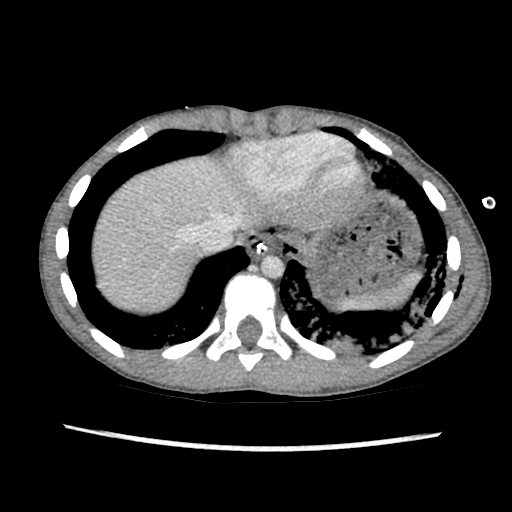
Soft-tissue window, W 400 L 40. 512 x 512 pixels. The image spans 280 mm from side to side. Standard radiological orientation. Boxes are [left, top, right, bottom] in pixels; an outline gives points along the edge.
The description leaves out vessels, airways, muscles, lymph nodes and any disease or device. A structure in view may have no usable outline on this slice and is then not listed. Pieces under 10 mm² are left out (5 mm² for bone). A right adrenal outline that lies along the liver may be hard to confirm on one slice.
Axial CT, 7-year-old male, IV contrast given.
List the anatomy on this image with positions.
Vertebral canal: [237, 319, 261, 343]. The right lung is at outline 168,129 216,132 222,134 224,140 206,153 180,157 135,173 108,196 91,233 90,260 96,289 114,308 147,317 169,310 181,299 202,260 240,246 249,262 227,281 215,313 197,336 158,348 139,349 114,340 86,317 68,271 68,225 92,178 107,162 157,132; area 38.0 cm². Left lung: outline 332,125 349,129 371,148 394,158 409,170 447,224 447,278 443,294 421,327 405,340 373,356 362,355 346,341 318,343 304,337 292,325 277,300 275,285 284,269 282,248 285,244 297,250 315,295 338,310 396,306 410,294 421,276 417,264 420,232 415,217 402,201 374,186 353,145 324,129; area 37.3 cm². The heart is at outline 305,131 325,132 343,138 355,148 363,165 365,187 362,194 349,209 328,219 299,220 268,209 248,189 228,157 229,148 240,142; area 28.1 cm². Esophagus at [249, 236, 271, 257]; area 1.2 cm². Liver: outline 198,156 213,157 229,167 257,213 258,228 239,245 202,257 191,270 181,295 166,309 141,313 117,306 100,290 93,264 93,235 104,205 118,188 135,176 163,164; area 52.3 cm². Spleen at outline 413,272 420,272 421,277 410,294 402,302 394,307 375,310 347,310 342,309 335,304 336,301 343,302 356,300 384,292 398,284; area 3.9 cm². Stomach at outline 378,196 385,196 402,206 416,225 419,250 412,267 398,282 376,293 345,300 326,297 312,274 314,243 322,234; area 24.2 cm². Bone: [55, 228, 68, 257]; [60, 273, 76, 306]; outline 85,175 89,177 87,187 80,199 72,206 69,204 69,197 71,191 77,182; outline 94,329 98,330 118,344 123,355 121,357 118,357 97,342 91,334 91,331; outline 141,127 144,129 147,137 135,145 123,151 120,151 118,147 121,143; outline 216,318 219,323 219,329 216,332 205,337 185,355 176,359 170,359 164,356 163,353 168,348 197,338 211,325; outline 240,275 263,278 271,285 274,302 273,306 267,309 272,311 275,329 291,352 286,359 275,350 264,348 257,343 262,334 262,325 251,314 246,315 238,322 236,335 240,341 239,345 227,349 216,360 210,359 206,354 225,329 226,290 231,281; [239, 353, 262, 370]; outline 284,316 287,317 290,324 302,337 328,348 333,352 333,357 330,359 322,359 316,357 304,348 294,338 283,331 280,327 282,318; outline 362,129 366,130 385,144 390,149 391,152 389,154 383,153 373,148 368,143 359,138 358,134; outline 407,341 412,342 412,345 402,356 392,362 376,368 370,366 370,364 381,354; outline 425,181 428,181 432,184 439,192 445,202 444,209 442,210 438,208 430,200 423,187 423,183; outline 449,291 452,293 451,303 443,317 438,322 435,323 432,316 433,312 444,295; [447, 236, 460, 269]. The body surface (skin) is at outline 199,105 243,109 310,106 358,116 401,137 458,193 471,212 485,245 491,289 485,311 473,331 447,353 392,381 362,391 326,397 290,397 258,392 203,395 169,391 126,379 85,352 59,325 42,290 39,242 46,214 69,178 123,129 154,114.